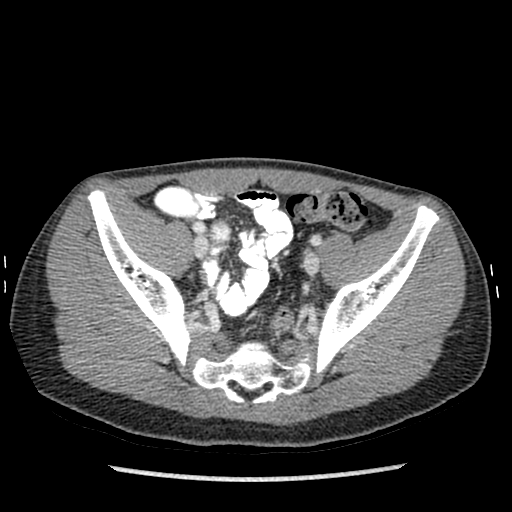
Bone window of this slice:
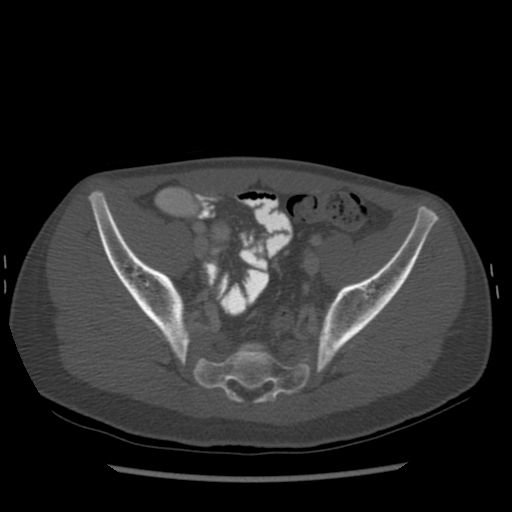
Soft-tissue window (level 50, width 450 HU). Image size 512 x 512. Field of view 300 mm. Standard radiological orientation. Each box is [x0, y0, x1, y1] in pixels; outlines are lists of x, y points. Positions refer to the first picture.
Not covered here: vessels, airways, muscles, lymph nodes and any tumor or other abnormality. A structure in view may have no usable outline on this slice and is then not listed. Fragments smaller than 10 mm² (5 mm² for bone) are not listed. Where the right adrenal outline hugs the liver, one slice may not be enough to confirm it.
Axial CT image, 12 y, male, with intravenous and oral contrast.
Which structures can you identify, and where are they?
The small intestine is at outline 249,189 277,193 278,206 291,222 293,237 267,261 269,281 261,294 246,313 235,317 220,308 200,279 200,267 211,248 209,234 212,225 196,217 201,205 193,194 211,197 with a hole 227,197 248,206 265,228 263,232 249,228 238,233 241,242 238,256 247,264 247,269 237,283 230,280 229,270 224,270 219,264 229,244 232,226 216,214 216,205; about 23.4 cm² on this slice. Large intestine: outline 167,185 177,185 189,188 194,199 199,204 199,211 194,216 188,218 177,217 160,211 154,205 153,200 157,192; outline 282,304 287,304 292,308 294,313 294,320 290,330 287,333 283,335 276,335 270,331 268,326 274,313; outline 335,190 348,190 363,199 369,211 369,219 363,225 352,231 345,231 327,220 296,223 290,218 284,208 285,201 292,194 321,194; about 15.2 cm² on this slice. The skeleton is at outline 96,190 103,192 113,218 133,252 142,261 168,276 181,296 183,321 187,326 192,325 192,328 187,328 190,341 184,364 159,334 161,331 140,309 110,265 88,199; outline 245,344 261,345 261,350 268,353 284,369 289,364 307,364 310,369 305,384 290,394 280,392 273,401 255,403 255,399 272,390 274,387 272,381 248,388 235,379 229,379 226,385 243,400 240,402 231,400 220,387 207,388 196,381 193,370 200,358 210,362 223,362; outline 421,205 432,210 438,220 431,227 406,280 375,318 347,341 318,372 318,338 329,305 343,286 365,279 388,261 411,229. The outer skin contour is at outline 231,156 279,158 330,166 423,190 444,201 469,236 489,283 490,347 485,366 476,381 443,405 392,427 354,439 307,448 202,447 149,439 81,415 44,395 22,359 12,332 10,314 14,287 25,257 57,206 77,184 100,172.